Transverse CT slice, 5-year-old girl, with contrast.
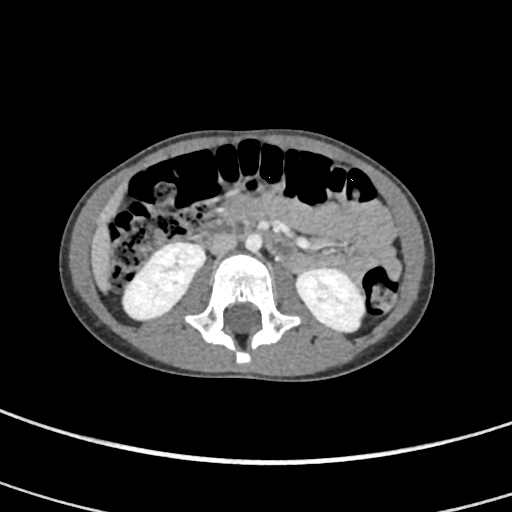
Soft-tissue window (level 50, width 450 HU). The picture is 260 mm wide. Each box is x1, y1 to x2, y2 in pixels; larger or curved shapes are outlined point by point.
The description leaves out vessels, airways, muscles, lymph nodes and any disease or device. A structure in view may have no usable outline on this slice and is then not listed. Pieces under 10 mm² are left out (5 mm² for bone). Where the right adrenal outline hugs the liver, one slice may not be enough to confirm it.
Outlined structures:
| Organ or tissue | Where |
|---|---|
| Liver | outline [122, 183, 125, 183, 127, 187, 115, 213, 107, 221, 109, 238, 109, 263, 107, 288, 104, 292, 96, 281, 93, 269, 93, 233, 96, 221, 102, 209, 117, 187] |
| Large intestine | outline [240, 138, 257, 138, 351, 162, 369, 177, 378, 195, 360, 204, 329, 201, 310, 206, 284, 197, 282, 190, 276, 187, 255, 194, 233, 187, 219, 198, 215, 204, 215, 216, 200, 231, 185, 240, 162, 245, 129, 280, 120, 295, 110, 291, 108, 223, 124, 198, 128, 178, 167, 158]; x1=359 y1=265 x2=400 y2=317 |
| Right kidney | outline [173, 243, 199, 246, 205, 255, 203, 263, 194, 272, 181, 297, 167, 312, 147, 320, 130, 316, 123, 305, 128, 284, 154, 254, 162, 247] |
| Duodenum | outline [230, 217, 252, 221, 261, 230, 286, 238, 294, 245, 294, 254, 290, 258, 286, 259, 281, 259, 277, 255, 273, 255, 259, 233, 251, 233, 244, 239, 239, 239, 232, 233, 222, 232, 207, 246, 203, 246, 199, 243, 198, 237, 209, 223, 220, 218] |
| Small intestine | outline [268, 190, 277, 190, 286, 200, 311, 208, 329, 203, 359, 206, 379, 200, 393, 219, 395, 232, 392, 244, 401, 264, 399, 277, 391, 277, 382, 263, 366, 268, 357, 280, 330, 266, 309, 267, 292, 273, 284, 262, 297, 253, 342, 256, 349, 251, 351, 243, 345, 239, 304, 233, 275, 218, 253, 220, 219, 216, 226, 209, 222, 204, 228, 198, 236, 194, 253, 197] |
| Spinal canal | x1=229 y1=306 x2=255 y2=332 |
| Left kidney | outline [315, 268, 339, 270, 347, 275, 356, 286, 364, 304, 364, 312, 361, 322, 355, 330, 344, 332, 325, 325, 313, 315, 299, 295, 296, 289, 298, 277, 303, 272] |
| Bones | outline [235, 255, 252, 258, 265, 267, 271, 279, 276, 309, 283, 315, 295, 316, 299, 320, 272, 343, 263, 343, 256, 347, 252, 345, 253, 337, 262, 327, 262, 315, 259, 308, 247, 300, 236, 300, 223, 310, 222, 330, 231, 339, 232, 348, 207, 341, 186, 319, 206, 309, 212, 295, 216, 271, 224, 260]; x1=236 y1=352 x2=249 y2=362 |
| Skin surface | outline [277, 129, 312, 132, 343, 142, 388, 170, 414, 197, 431, 235, 434, 275, 427, 306, 412, 331, 375, 361, 343, 375, 312, 381, 173, 374, 136, 363, 99, 341, 73, 312, 60, 279, 62, 236, 73, 209, 84, 193, 103, 175, 133, 156, 180, 134, 206, 130, 247, 134] |